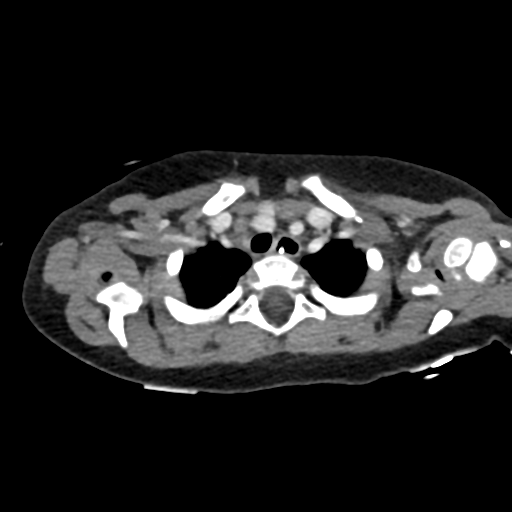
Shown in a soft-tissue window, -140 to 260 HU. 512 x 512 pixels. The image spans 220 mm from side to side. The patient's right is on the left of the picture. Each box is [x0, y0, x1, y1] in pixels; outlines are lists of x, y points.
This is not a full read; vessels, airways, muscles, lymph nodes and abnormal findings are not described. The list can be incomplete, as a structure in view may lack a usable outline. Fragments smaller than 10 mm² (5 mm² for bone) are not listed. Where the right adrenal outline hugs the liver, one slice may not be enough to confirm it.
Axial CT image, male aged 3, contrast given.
Anatomy:
- Right lung: outline 210,245 218,245 226,250 237,250 249,259 249,265 238,276 233,288 227,291 218,301 211,305 199,306 191,302 182,281 181,271 186,258 196,255 202,248
- Spinal canal: outline 272,287 279,287 284,289 293,301 291,313 287,320 282,324 274,323 271,321 265,315 260,307 264,293 269,288
- Esophagus: outline 281,233 291,234 299,241 300,250 296,256 290,257 278,253 272,253 272,249 276,238
- Left lung: outline 334,228 337,228 337,233 340,236 353,239 363,250 368,267 367,279 362,289 357,294 348,297 331,295 321,289 300,263 305,255 316,251 322,245
- Bones: outline 118,282 123,282 128,287 139,293 142,300 136,311 126,313 122,317 123,330 126,341 125,346 119,342 108,326 110,308 105,303 98,301 96,298 101,291; outline 238,286 241,287 240,296 223,314 212,320 196,323 185,323 176,319 172,315 165,302 165,298 169,296 197,310 209,310 216,306; [166, 249, 182, 275]; outline 224,183 240,185 243,187 244,191 229,205 216,214 208,215 204,213 202,211 204,205 210,198 219,191; outline 298,294 301,294 311,304 322,308 325,311 325,317 323,319 312,316 305,317 289,329 278,334 247,320 238,320 232,322 229,320 230,316 251,295 254,295 257,298 258,309 266,322 274,328 281,328 289,320 294,310 295,296; outline 269,256 287,258 294,263 297,266 297,269 291,278 295,281 303,279 302,285 295,288 290,288 280,284 273,284 263,287 261,289 255,288 252,284 254,282 258,282 259,277 254,269 254,265; outline 312,176 316,176 321,184 327,190 346,201 354,210 355,214 361,219 361,221 357,221 353,217 345,217 340,215 322,203 309,188 303,185 303,182; outline 313,287 317,287 327,294 337,298 352,298 365,296 368,294 375,294 376,300 373,306 365,313 350,315 338,314 328,309 313,295; [366, 248, 382, 270]; [408, 253, 420, 272]; [412, 284, 438, 294]; [429, 309, 452, 333]; outline 457,238 468,239 471,242 472,249 480,242 486,242 491,248 496,258 496,262 493,268 481,281 472,279 462,265 449,267 445,264 444,254 451,242
- Skin surface: outline 198,149 373,154 433,168 472,185 511,216 510,349 486,347 431,369 363,384 300,385 237,394 188,394 151,389 116,377 57,346 32,323 22,299 30,258 46,228 63,211 133,168 165,155